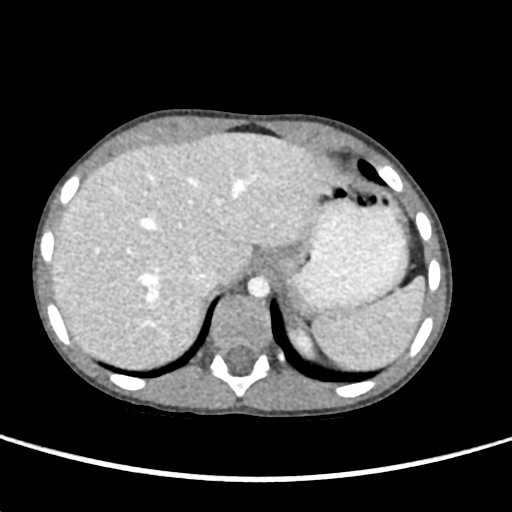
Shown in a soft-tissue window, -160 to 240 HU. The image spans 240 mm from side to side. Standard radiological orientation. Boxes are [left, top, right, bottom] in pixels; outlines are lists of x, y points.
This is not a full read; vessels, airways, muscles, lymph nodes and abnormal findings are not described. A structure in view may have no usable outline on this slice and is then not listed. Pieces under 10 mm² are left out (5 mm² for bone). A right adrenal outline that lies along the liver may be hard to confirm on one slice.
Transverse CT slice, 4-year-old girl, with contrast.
Structures:
Spinal canal: [229, 347, 252, 369]
Left lung: outline 274,309 276,309 279,315 281,332 293,354 307,368 325,374 329,377 322,378 311,375 304,370 298,368 289,360 286,354 286,350 277,341 274,335 274,330 272,328 272,315; [360, 163, 378, 180]
Esophagus: [251, 249, 291, 285]
Liver: outline 227,132 272,136 309,148 329,160 329,171 302,229 285,245 253,248 241,273 231,283 223,284 213,272 202,272 191,280 194,293 206,302 193,341 174,359 149,368 127,368 92,355 72,335 54,292 55,244 66,208 89,176 128,150 149,145 179,144
Spleen: outline 419,275 424,278 421,312 409,344 396,359 378,368 356,370 343,367 325,355 313,332 315,322 344,316 378,302 402,289
Stomach: outline 337,164 396,199 408,227 407,267 401,281 392,290 366,305 338,315 301,317 285,303 286,284 294,267 300,237 332,168
Left kidney: outline 291,327 301,328 306,333 315,349 316,357 309,358 305,356 294,345 288,332 288,329
Bones: [41, 232, 54, 261]; [48, 305, 69, 343]; [60, 176, 78, 203]; [111, 374, 144, 390]; outline 217,355 222,359 225,364 228,374 233,377 249,376 252,373 256,362 262,355 264,355 267,360 268,368 265,372 266,374 263,377 252,382 241,395 238,395 226,381 219,378 213,373 211,365 214,358; [336, 381, 373, 397]; [379, 166, 402, 191]; [410, 318, 432, 355]; [416, 212, 431, 239]; [428, 260, 440, 290]
Skin surface: outline 179,108 249,114 309,114 337,120 379,143 415,180 433,207 445,235 451,264 451,302 445,326 434,349 401,387 365,407 318,417 175,413 115,398 83,379 61,357 40,319 32,284 34,238 44,205 64,172 109,132 144,114